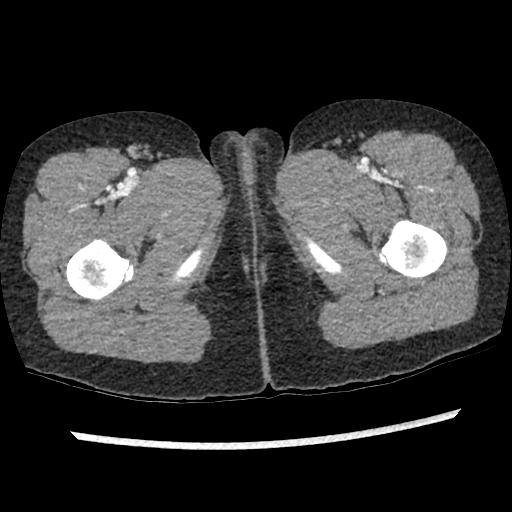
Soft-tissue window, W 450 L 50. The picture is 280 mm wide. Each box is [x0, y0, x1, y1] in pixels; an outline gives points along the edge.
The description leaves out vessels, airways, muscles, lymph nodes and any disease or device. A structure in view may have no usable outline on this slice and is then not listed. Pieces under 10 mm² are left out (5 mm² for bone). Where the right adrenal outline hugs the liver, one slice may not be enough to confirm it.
Transverse CT slice, 9-year-old female, IV contrast given.
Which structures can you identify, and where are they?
| Structure | Location |
|---|---|
| Upper right femur | outline 98,239 104,241 120,257 130,262 132,275 129,280 103,297 90,299 77,293 71,287 66,276 66,267 77,251 |
| Upper left femur | outline 402,220 429,228 443,238 446,245 445,257 441,264 431,273 420,277 412,277 390,268 380,260 380,252 390,238 395,224 |
| Remaining bones | outline 197,250 200,250 201,252 196,266 188,275 181,276 178,278 178,280 176,279 176,272 180,266; outline 309,240 316,244 340,266 340,270 338,272 333,273 327,271 316,261 308,246 |
| Body surface (skin) | outline 358,99 399,100 444,112 467,126 489,153 510,219 510,293 500,325 491,338 416,371 376,381 319,390 269,390 244,397 199,401 167,402 109,395 74,381 41,374 24,361 1,299 1,212 20,158 38,137 74,120 126,111 171,116 203,139 223,132 254,128 286,132 323,106 |